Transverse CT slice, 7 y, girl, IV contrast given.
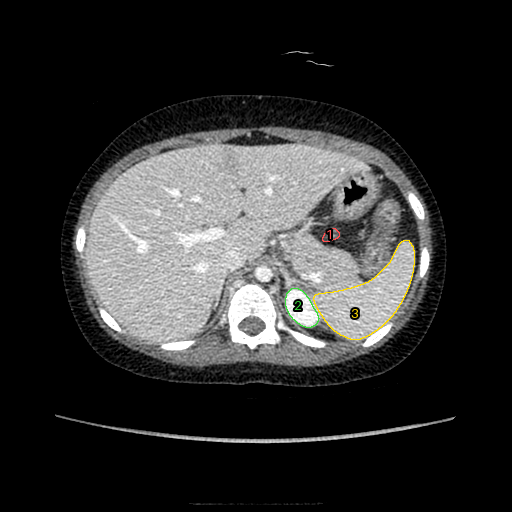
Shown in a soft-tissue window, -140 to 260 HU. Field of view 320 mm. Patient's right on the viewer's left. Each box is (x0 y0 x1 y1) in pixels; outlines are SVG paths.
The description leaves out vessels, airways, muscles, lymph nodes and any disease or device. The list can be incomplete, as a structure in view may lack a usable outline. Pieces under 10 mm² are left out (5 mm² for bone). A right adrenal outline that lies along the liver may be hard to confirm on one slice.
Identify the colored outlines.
1: small bowel
2: left kidney
3: spleen
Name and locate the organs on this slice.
Vertebral canal: outline M247 318L259 319L263 323V328L254 334L246 333L238 326L243 320Z
Liver: outline M280 143L329 150L360 160L369 167L338 182L297 224L289 228H274L258 257L224 275L215 288L209 316L197 332L176 339L155 340L125 329L100 299L86 262L91 219L110 185L133 166L174 150L203 145L248 147Z
Spleen: outline M403 240H409L413 246L414 265L407 291L393 315L377 330L360 339H350L334 331L318 311L313 300L314 295L367 282L390 261L398 244Z
Stomach: outline M367 170L372 171L379 180L381 190L378 199L370 209L357 219L350 222L339 223L333 217L331 209L333 195L337 186L345 179Z
Pancreas: outline M301 231L306 232L316 242L324 246L341 250L350 255L355 261L361 282L327 291L319 286L321 277L317 273L296 270L290 261V243L295 235Z
Small bowel: (322 228 339 241)
Large bowel: outline M385 198H393L399 203L401 207L400 216L391 235L389 258L375 274L365 277L360 269V256L366 241L372 232L373 213L378 204Z
Right adrenal: (213 278 225 310)
Left adrenal: (279 264 299 288)
Left kidney: outline M291 288H298L302 290L309 298L319 318L315 325L311 327L302 326L292 319L289 315L285 306V297L286 293Z
Bone: (76 228 85 251); (100 309 120 331); (162 340 192 350); outline M248 284L257 285L265 291L274 309L276 314L274 328L279 338L272 344L259 343L251 348L245 343L234 342L232 340L228 310L234 294L240 288L239 287Z with a hole M251 312L265 322V329L252 337L239 330L237 327L238 323Z; outline M292 332L302 333L304 335L323 342L324 345L322 347H314L303 344L295 338Z; outline M390 323L391 325L389 330L379 340L369 346H365L363 344L367 338L373 333Z; (408 193 423 219); (419 248 429 276)
Body surface (skin): outline M223 94L305 98L356 112L386 131L422 174L443 221L447 249L445 277L429 328L413 351L395 367L375 377L327 387L173 383L141 377L113 365L101 357L83 336L68 303L60 263L62 225L76 186L100 153L140 118L177 102Z